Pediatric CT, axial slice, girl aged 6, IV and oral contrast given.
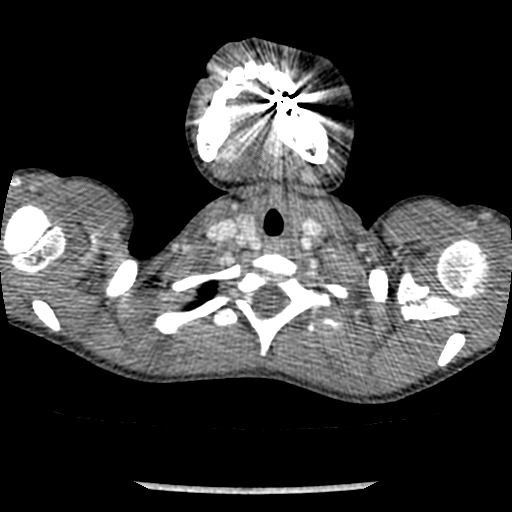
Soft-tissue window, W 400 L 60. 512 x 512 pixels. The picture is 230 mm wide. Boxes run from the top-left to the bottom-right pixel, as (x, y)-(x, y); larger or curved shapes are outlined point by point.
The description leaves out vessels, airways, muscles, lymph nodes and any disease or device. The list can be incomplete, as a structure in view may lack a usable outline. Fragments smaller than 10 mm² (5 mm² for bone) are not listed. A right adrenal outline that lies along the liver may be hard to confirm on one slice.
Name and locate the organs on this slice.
[{"structure": "spinal canal", "location": ["outline (267, 283) (275, 283) (280, 286) (283, 291) (284, 298) (284, 303) (281, 311) (276, 317) (271, 320) (261, 319) (257, 315) (252, 304) (252, 297) (254, 293) (261, 286)"]},
{"structure": "right lung", "location": ["(188, 281)-(217, 308)"]},
{"structure": "skeleton", "location": ["outline (24, 206) (32, 206) (41, 210) (47, 218) (50, 225) (45, 229) (43, 235) (55, 227) (60, 228) (65, 243) (63, 251) (59, 255) (50, 259) (44, 267) (32, 273) (24, 269) (18, 269) (11, 262) (15, 254) (10, 254) (4, 248) (3, 242) (9, 220) (18, 209)", "(33, 300)-(59, 330)", "outline (122, 260) (129, 260) (135, 263) (136, 275) (132, 285) (129, 289) (124, 292) (126, 295) (118, 294) (116, 296) (113, 296) (109, 294) (107, 290) (110, 284) (109, 283)", "outline (216, 297) (227, 298) (227, 300) (217, 309) (205, 316) (198, 317) (182, 323) (175, 329) (173, 333) (164, 333) (155, 326) (157, 319) (164, 313) (171, 311) (189, 312)", "outline (235, 266) (238, 267) (239, 270) (237, 275) (232, 277) (208, 277) (195, 283) (191, 287) (178, 292) (176, 292) (173, 288) (175, 282) (182, 280) (184, 278) (187, 279) (195, 276) (211, 276) (229, 270)", "outline (237, 68) (243, 73) (242, 80) (235, 83) (233, 82) (231, 87) (239, 88) (239, 91) (234, 96) (227, 96) (223, 99) (223, 107) (228, 112) (225, 121) (227, 133) (215, 151) (218, 157) (206, 161) (198, 152) (196, 140) (198, 124) (196, 121) (211, 107) (216, 93) (221, 90) (229, 80) (228, 78) (230, 74)", "(214, 309)-(236, 325)", "outline (247, 273) (254, 273) (264, 281) (263, 284) (249, 292) (250, 295) (248, 297) (250, 300) (247, 303) (254, 317) (260, 322) (274, 318) (292, 302) (290, 297) (279, 285) (291, 278) (295, 278) (306, 290) (311, 290) (319, 295) (326, 294) (329, 305) (311, 305) (295, 315) (275, 333) (265, 353) (262, 355) (259, 334) (236, 302) (236, 300) (244, 300) (249, 293) (241, 290) (237, 283)", "(246, 63)-(257, 77)", "outline (265, 254) (278, 254) (287, 259) (296, 266) (294, 272) (291, 274) (275, 274) (266, 268) (254, 265) (253, 260)", "(259, 65)-(293, 92)", "outline (274, 90) (284, 97) (291, 100) (295, 99) (297, 101) (296, 105) (300, 109) (308, 112) (318, 121) (327, 138) (327, 157) (323, 163) (317, 164) (306, 160) (297, 150) (284, 141) (276, 120) (278, 113) (277, 103) (275, 101) (272, 102) (267, 97) (273, 95)", "(327, 284)-(346, 297)", "outline (377, 269) (382, 270) (387, 276) (386, 296) (383, 300) (379, 301) (376, 301) (374, 299) (368, 284) (371, 273)", "outline (406, 274) (409, 274) (417, 285) (421, 287) (428, 287) (428, 293) (424, 297) (420, 298) (422, 302) (425, 302) (431, 297) (445, 298) (447, 304) (455, 306) (459, 309) (458, 312) (456, 314) (435, 317) (427, 320) (412, 318) (405, 319) (401, 312) (401, 307) (404, 304) (398, 302) (397, 294) (402, 278)", "outline (461, 240) (467, 240) (477, 245) (479, 254) (484, 258) (482, 263) (486, 266) (483, 269) (486, 274) (472, 286) (474, 289) (478, 288) (483, 291) (468, 297) (462, 297) (451, 293) (439, 279) (437, 270) (438, 262) (443, 252) (455, 242)", "(438, 333)-(465, 365)"]},
{"structure": "outer skin contour", "location": ["outline (245, 39) (263, 39) (315, 53) (330, 61) (344, 77) (353, 101) (355, 125) (342, 193) (358, 213) (374, 217) (404, 199) (427, 195) (485, 206) (510, 219) (510, 304) (495, 342) (480, 359) (443, 381) (402, 399) (359, 404) (269, 379) (234, 378) (177, 383) (139, 381) (102, 369) (22, 329) (9, 317) (1, 304) (0, 230) (1, 207) (15, 177) (24, 170) (42, 169) (97, 180) (115, 191) (127, 204) (132, 216) (135, 248) (142, 253) (159, 249) (192, 218) (211, 194) (186, 140) (185, 119) (192, 92) (213, 55) (225, 45)"]}]